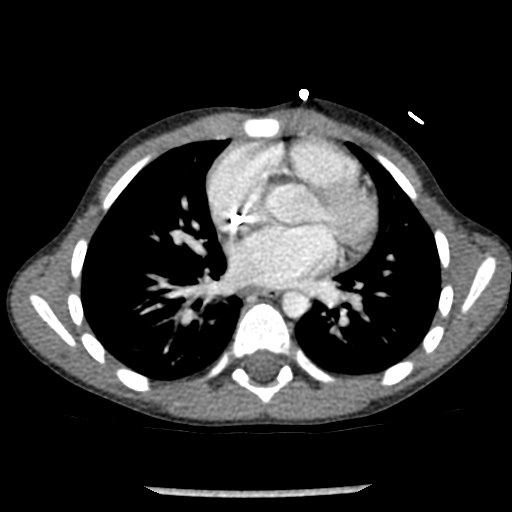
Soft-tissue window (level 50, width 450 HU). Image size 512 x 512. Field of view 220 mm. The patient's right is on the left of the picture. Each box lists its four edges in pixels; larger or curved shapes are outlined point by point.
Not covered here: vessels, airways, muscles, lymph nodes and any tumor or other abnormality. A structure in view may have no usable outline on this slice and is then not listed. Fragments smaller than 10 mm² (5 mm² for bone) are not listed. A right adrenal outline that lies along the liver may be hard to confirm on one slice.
CT, axial slice, male, 5 years old, IV and oral contrast given.
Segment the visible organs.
- Right lung: outline (210, 138) (228, 140) (209, 172) (206, 185) (211, 215) (227, 260) (220, 285) (225, 292) (240, 297) (243, 307) (229, 345) (214, 363) (183, 379) (154, 380) (114, 359) (92, 333) (80, 298) (82, 266) (94, 229) (130, 181) (170, 148)
- Heart: outline (312, 136) (329, 140) (342, 148) (359, 163) (371, 180) (376, 200) (371, 242) (355, 262) (322, 279) (285, 288) (246, 283) (234, 273) (214, 224) (208, 196) (212, 176) (223, 158) (238, 146) (252, 141)
- Spinal canal: left=248, top=352, right=277, bottom=380
- Esophagus: left=258, top=288, right=281, bottom=298
- Left lung: outline (354, 149) (363, 151) (376, 161) (415, 207) (433, 236) (440, 270) (437, 306) (418, 344) (394, 363) (361, 373) (323, 367) (304, 351) (296, 337) (297, 324) (308, 314) (317, 313) (326, 318) (330, 330) (338, 334) (349, 324) (352, 313) (360, 314) (364, 310) (362, 285) (356, 283) (349, 291) (338, 279) (369, 252) (379, 231) (376, 185)
- Bones: outline (32, 295) (41, 298) (48, 305) (58, 321) (73, 339) (74, 345) (70, 345) (65, 341) (43, 319) (32, 303) (30, 298); left=68, top=294, right=82, bottom=324; left=71, top=240, right=86, bottom=276; left=82, top=334, right=104, bottom=362; outline (147, 157) (148, 159) (145, 163) (131, 178) (113, 201) (105, 208) (103, 205) (104, 200) (118, 180) (132, 166); left=117, top=369, right=147, bottom=390; left=211, top=355, right=227, bottom=375; outline (284, 366) (287, 366) (290, 369) (291, 379) (265, 402) (257, 394) (241, 385) (232, 376) (237, 369) (241, 369) (248, 377) (248, 383) (250, 385) (262, 388) (273, 387) (278, 384) (279, 382) (277, 378) (281, 369); left=233, top=304, right=289, bottom=356; left=244, top=119, right=278, bottom=136; outline (298, 351) (300, 351) (313, 366) (331, 378) (331, 380) (324, 381) (318, 379) (302, 367) (297, 359); outline (379, 155) (392, 163) (405, 176) (414, 189) (416, 195) (414, 198) (411, 197) (401, 187) (389, 170) (380, 161) (378, 157); left=383, top=362, right=412, bottom=384; left=423, top=326, right=443, bottom=352; left=435, top=231, right=449, bottom=266; left=439, top=286, right=453, bottom=315; outline (488, 258) (492, 258) (494, 260) (494, 269) (491, 277) (471, 305) (465, 311) (463, 311) (462, 307) (470, 292) (478, 269)
- Skin surface: outline (298, 97) (303, 100) (316, 97) (346, 106) (392, 130) (414, 149) (459, 210) (510, 242) (510, 303) (492, 329) (466, 355) (406, 399) (366, 417) (313, 426) (202, 427) (156, 419) (98, 396) (54, 372) (25, 347) (6, 311) (8, 287) (21, 266) (63, 227) (96, 171) (124, 140) (149, 124) (185, 110) (262, 107)